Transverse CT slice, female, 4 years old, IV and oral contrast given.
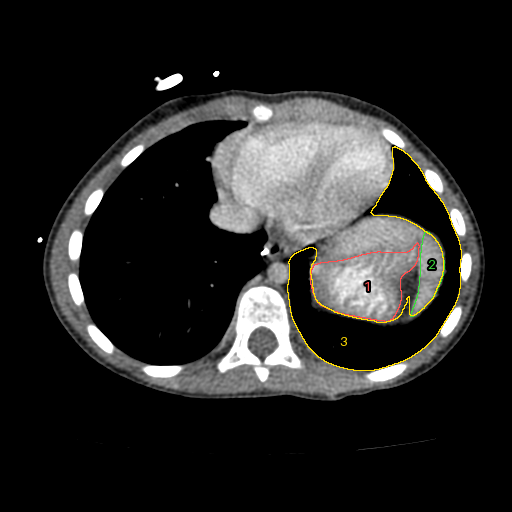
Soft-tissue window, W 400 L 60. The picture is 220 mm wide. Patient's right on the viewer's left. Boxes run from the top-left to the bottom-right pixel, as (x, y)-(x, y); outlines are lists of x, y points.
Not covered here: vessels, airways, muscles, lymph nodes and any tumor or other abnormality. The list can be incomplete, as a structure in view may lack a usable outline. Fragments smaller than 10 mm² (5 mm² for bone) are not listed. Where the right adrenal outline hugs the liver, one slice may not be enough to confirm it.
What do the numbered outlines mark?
1: stomach
2: spleen
3: left lung
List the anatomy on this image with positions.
- Right lung: outline (205, 122) (239, 124) (218, 139) (203, 158) (209, 165) (214, 192) (207, 208) (207, 219) (215, 229) (230, 234) (250, 236) (260, 233) (263, 238) (259, 250) (261, 267) (239, 288) (229, 321) (209, 350) (180, 363) (152, 363) (119, 347) (92, 316) (80, 280) (82, 246) (94, 213) (124, 171) (162, 140)
- Heart: outline (292, 121) (348, 124) (380, 136) (393, 153) (392, 173) (386, 186) (359, 211) (301, 236) (270, 225) (235, 232) (214, 223) (210, 211) (218, 191) (212, 161) (220, 142) (245, 127)
- Spinal canal: (248, 327)-(276, 355)
- Esophagus: (261, 238)-(292, 260)
- Left lung: outline (394, 146) (407, 153) (418, 165) (449, 214) (461, 249) (459, 294) (436, 336) (420, 351) (379, 369) (347, 369) (318, 357) (298, 331) (289, 306) (288, 261) (300, 250) (316, 249) (310, 269) (313, 292) (318, 302) (335, 312) (385, 322) (401, 313) (408, 296) (411, 315) (424, 307) (433, 297) (442, 275) (443, 258) (438, 243) (430, 234) (405, 219) (370, 212) (389, 182)
- Stomach: outline (417, 242) (417, 261) (400, 279) (401, 300) (392, 319) (384, 321) (343, 314) (316, 301) (310, 284) (314, 264) (377, 251) (406, 252)
- Liver: outline (387, 215) (406, 218) (419, 227) (419, 236) (409, 247) (397, 250) (371, 249) (333, 258) (320, 258) (318, 256) (323, 245) (334, 236) (363, 220)
- Spleen: outline (426, 231) (436, 239) (441, 247) (444, 260) (443, 275) (431, 300) (415, 315) (410, 316) (418, 292) (421, 244) (424, 232)
- Skeleton: (68, 231)-(81, 259); (68, 274)-(83, 304); (85, 190)-(102, 214); (88, 325)-(112, 352); (121, 145)-(142, 165); (144, 366)-(180, 377); outline (260, 286) (276, 291) (283, 300) (289, 327) (290, 346) (300, 363) (299, 367) (266, 364) (265, 359) (275, 351) (279, 344) (273, 331) (260, 325) (249, 334) (247, 348) (259, 360) (259, 365) (268, 371) (263, 381) (258, 377) (253, 364) (243, 363) (224, 371) (218, 367) (236, 339) (238, 308) (243, 295) (251, 288); (253, 106)-(271, 119); (367, 364)-(405, 381); (382, 129)-(404, 147); (425, 170)-(442, 192); (441, 307)-(461, 335); (450, 209)-(465, 235); (461, 254)-(471, 280)
- Outer skin contour: outline (225, 90) (313, 90) (364, 100) (401, 121) (449, 172) (477, 224) (483, 249) (483, 279) (477, 305) (467, 327) (430, 368) (403, 383) (338, 399) (289, 396) (195, 398) (161, 391) (120, 375) (89, 355) (63, 326) (46, 290) (43, 259) (52, 225) (72, 190) (117, 139) (166, 100)